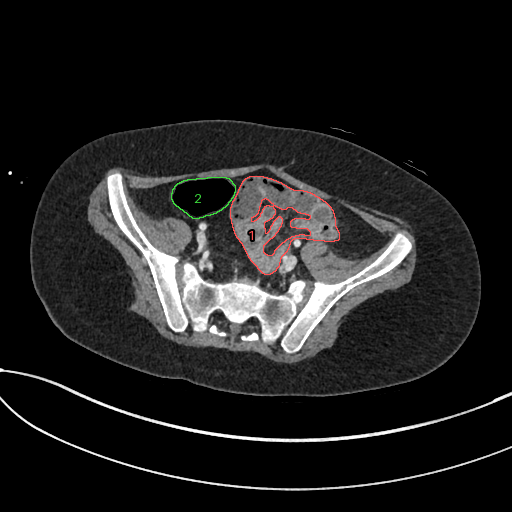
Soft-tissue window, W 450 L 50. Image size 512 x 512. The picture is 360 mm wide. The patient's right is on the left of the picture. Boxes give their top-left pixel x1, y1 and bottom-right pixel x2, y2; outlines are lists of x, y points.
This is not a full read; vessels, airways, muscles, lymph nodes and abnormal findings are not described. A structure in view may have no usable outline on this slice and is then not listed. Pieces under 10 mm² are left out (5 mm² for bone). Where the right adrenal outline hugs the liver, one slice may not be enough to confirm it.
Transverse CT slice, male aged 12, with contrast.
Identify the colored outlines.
1: small intestine
2: large intestine
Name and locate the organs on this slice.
Small intestine: outline [249, 176, 271, 178, 294, 190, 310, 192, 325, 201, 333, 210, 339, 239, 324, 241, 295, 238, 281, 257, 276, 270, 270, 274, 262, 273, 236, 237, 230, 218, 232, 201, 242, 181] with a hole [265, 198, 273, 205, 266, 205, 252, 221, 251, 218, 258, 213, 261, 201] with a hole [274, 205, 281, 209, 291, 207, 309, 215, 308, 219, 292, 219, 290, 226, 306, 228, 310, 234, 291, 236, 268, 255, 263, 251, 263, 246, 282, 223, 282, 218, 278, 216, 265, 232, 264, 223, 275, 214]
Large intestine: x1=171 y1=177 x2=235 y2=218
Skeleton: outline [114, 174, 119, 174, 121, 177, 129, 210, 146, 239, 158, 251, 177, 259, 174, 264, 175, 280, 181, 307, 187, 320, 182, 331, 176, 331, 169, 325, 147, 260, 114, 218, 108, 193, 108, 177]; outline [185, 264, 193, 266, 199, 277, 208, 284, 247, 284, 271, 296, 285, 296, 290, 299, 293, 296, 289, 292, 291, 284, 301, 281, 304, 283, 302, 297, 295, 304, 295, 314, 274, 339, 264, 340, 262, 326, 256, 315, 250, 315, 241, 322, 234, 322, 219, 307, 209, 313, 205, 328, 196, 330, 194, 327, 197, 324, 190, 317, 182, 299, 186, 285, 183, 279]; x1=210 y1=326 x2=225 y2=335; x1=242 y1=333 x2=257 y2=340; outline [398, 234, 404, 236, 411, 244, 403, 258, 389, 271, 359, 283, 347, 291, 330, 307, 297, 350, 286, 351, 282, 346, 282, 341, 308, 302, 315, 288, 314, 284, 316, 282, 335, 284, 356, 275, 372, 264]
Outer skin contour: outline [198, 120, 235, 120, 336, 135, 413, 172, 442, 195, 466, 225, 479, 264, 479, 306, 473, 325, 459, 348, 434, 370, 399, 385, 326, 397, 263, 397, 227, 393, 186, 381, 155, 377, 105, 359, 68, 339, 42, 304, 30, 269, 32, 226, 49, 180, 71, 154, 98, 138, 128, 130]